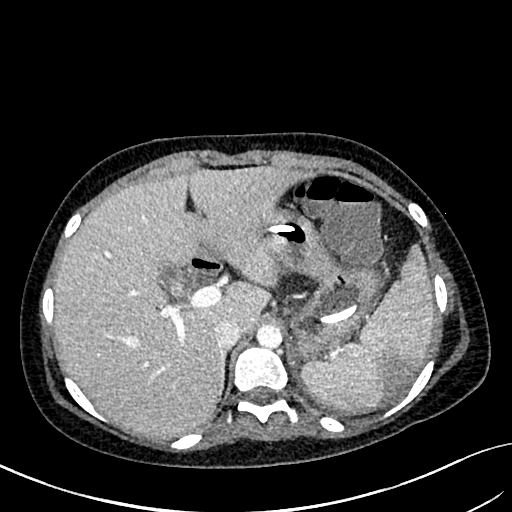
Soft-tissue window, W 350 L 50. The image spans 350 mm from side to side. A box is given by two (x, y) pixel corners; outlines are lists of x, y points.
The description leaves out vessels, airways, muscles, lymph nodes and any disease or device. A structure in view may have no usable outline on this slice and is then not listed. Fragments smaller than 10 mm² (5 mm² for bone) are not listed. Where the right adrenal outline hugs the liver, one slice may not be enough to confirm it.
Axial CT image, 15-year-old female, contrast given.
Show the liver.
Outline (250, 167) (306, 169) (315, 174) (290, 185) (258, 224) (257, 240) (265, 255) (277, 266) (276, 281) (267, 303) (245, 329) (231, 317) (220, 319) (213, 328) (213, 339) (223, 353) (220, 389) (213, 410) (201, 425) (174, 437) (151, 437) (115, 424) (73, 381) (56, 351) (56, 286) (72, 238) (93, 210) (122, 188) (190, 170) with a hole (163, 261) (189, 265) (193, 269) (196, 283) (186, 295) (172, 296) (160, 286) (154, 269); 204.6 cm².
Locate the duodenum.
Outline (193, 257) (200, 257) (207, 260) (219, 262) (222, 265) (222, 268) (218, 273) (214, 275) (201, 273) (196, 271) (192, 267) (190, 259); 2.0 cm².
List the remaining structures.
- Gallbladder: outline (163, 262) (168, 262) (177, 265) (185, 265) (189, 266) (192, 269) (195, 278) (195, 283) (186, 294) (181, 296) (175, 296) (166, 291) (161, 286) (156, 277) (155, 269) (157, 265); 5.0 cm²
- Spinal canal: outline (259, 386) (267, 387) (276, 391) (278, 394) (277, 399) (267, 404) (256, 404) (246, 400) (245, 392)
- Stomach: outline (274, 206) (292, 209) (308, 219) (343, 264) (375, 267) (387, 276) (375, 307) (359, 330) (341, 346) (320, 357) (303, 359) (294, 346) (289, 326) (291, 316) (316, 291) (318, 281) (280, 265) (264, 251) (258, 237) (260, 223); 44.8 cm²
- Large intestine: outline (320, 175) (333, 175) (357, 183) (379, 199) (382, 206) (380, 230) (384, 253) (374, 265) (343, 261) (320, 232) (320, 220) (306, 216) (292, 199) (292, 191) (298, 184); 26.2 cm²
- Spleen: outline (416, 243) (427, 266) (433, 295) (431, 337) (419, 372) (401, 395) (376, 409) (343, 412) (326, 405) (306, 386) (300, 372) (302, 366) (310, 360) (325, 361) (353, 342) (398, 278) (410, 248); 51.3 cm²
- Bones: outline (48, 289) (52, 291) (53, 295) (53, 312) (51, 321) (49, 322) (44, 315) (42, 307) (43, 297) (46, 290); outline (77, 214) (80, 217) (80, 223) (70, 235) (66, 236) (66, 226) (70, 219); outline (67, 378) (70, 379) (76, 385) (91, 404) (94, 411) (103, 419) (100, 419) (91, 414) (74, 399) (66, 386); outline (190, 434) (198, 434) (201, 437) (196, 443) (187, 448) (180, 449) (172, 446) (174, 442); outline (250, 348) (260, 348) (267, 352) (272, 352) (279, 358) (287, 377) (284, 386) (279, 389) (274, 389) (268, 385) (258, 384) (243, 391) (236, 385) (236, 363) (239, 356); outline (282, 399) (285, 401) (289, 408) (295, 412) (297, 418) (295, 421) (293, 422) (289, 414) (284, 410) (272, 411) (268, 415) (267, 419) (264, 422) (262, 422) (256, 415) (250, 411) (238, 409) (238, 404) (241, 401) (245, 401) (258, 406) (265, 406) (273, 404); outline (325, 417) (330, 417) (334, 419) (341, 424) (343, 428) (340, 431) (331, 431) (326, 429) (320, 422) (322, 418); outline (430, 362) (433, 363) (432, 370) (425, 385) (406, 404) (391, 414) (386, 415) (387, 412) (400, 404) (407, 397) (422, 370); outline (410, 204) (415, 204) (422, 210) (426, 218) (425, 225) (420, 224) (411, 215) (408, 207); outline (437, 275) (443, 281) (446, 289) (446, 305) (443, 311) (440, 309) (435, 295) (434, 280)
- Skin surface: outline (272, 132) (313, 132) (359, 142) (394, 163) (433, 202) (457, 238) (483, 302) (490, 356) (481, 383) (448, 410) (391, 437) (342, 455) (291, 465) (248, 469) (149, 465) (100, 453) (60, 432) (39, 410) (26, 382) (20, 353) (20, 310) (32, 260) (65, 196) (97, 163) (142, 142) (178, 136)